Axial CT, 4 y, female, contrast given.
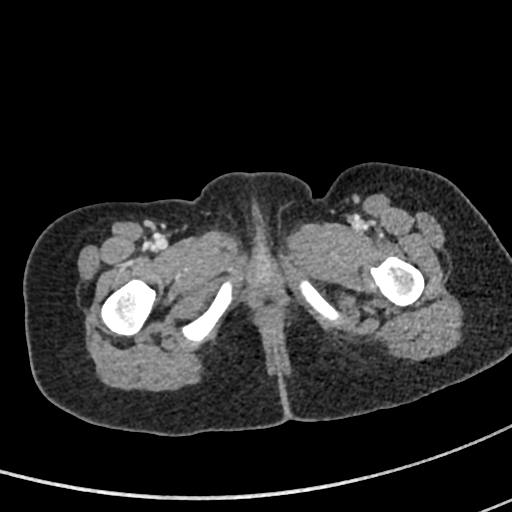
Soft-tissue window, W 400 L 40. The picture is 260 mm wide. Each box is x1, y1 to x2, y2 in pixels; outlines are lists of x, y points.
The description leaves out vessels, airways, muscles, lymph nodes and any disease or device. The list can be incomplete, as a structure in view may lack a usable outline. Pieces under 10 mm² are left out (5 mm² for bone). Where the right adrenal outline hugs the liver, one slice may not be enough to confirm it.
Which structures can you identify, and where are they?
[{"structure": "right proximal femur", "location": ["x1=101 y1=279 x2=155 y2=335"]},
{"structure": "left proximal femur", "location": ["x1=370 y1=256 x2=424 y2=305"]},
{"structure": "other bones", "location": ["outline [227, 282, 231, 287, 231, 298, 229, 303, 205, 336, 200, 340, 189, 339, 184, 334, 183, 328, 203, 315, 208, 310, 221, 287]", "outline [305, 281, 337, 313, 336, 318, 330, 319, 326, 317, 307, 300, 301, 288, 301, 284]"]},
{"structure": "outer skin contour", "location": ["outline [370, 162, 412, 166, 443, 176, 471, 201, 510, 249, 510, 358, 417, 401, 367, 415, 186, 437, 133, 433, 92, 425, 60, 409, 42, 393, 28, 357, 23, 277, 36, 240, 56, 219, 77, 208, 103, 202, 187, 198, 219, 176, 233, 172, 281, 172, 320, 190, 347, 169]"]}]